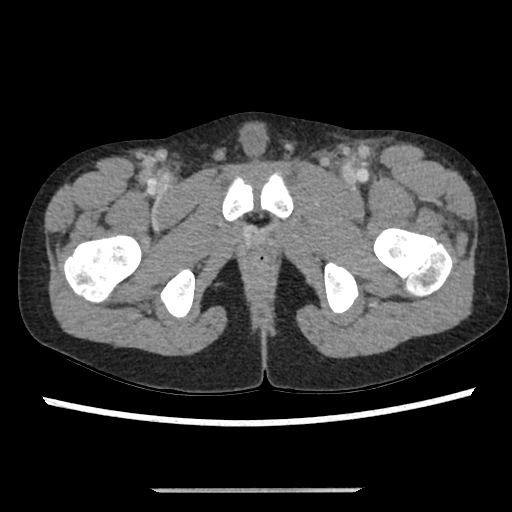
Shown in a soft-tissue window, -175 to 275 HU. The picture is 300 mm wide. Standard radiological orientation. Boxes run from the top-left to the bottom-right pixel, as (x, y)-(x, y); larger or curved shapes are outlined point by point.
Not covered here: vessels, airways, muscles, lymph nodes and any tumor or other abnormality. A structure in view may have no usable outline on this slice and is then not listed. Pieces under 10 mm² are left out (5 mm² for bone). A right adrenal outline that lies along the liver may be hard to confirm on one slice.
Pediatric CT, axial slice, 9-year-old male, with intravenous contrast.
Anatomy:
Rectum at (248, 251)-(271, 274); 1.6 cm². Prostate at (248, 232)-(268, 250); 1.1 cm². Right proximal femur at outline (116, 235) (132, 237) (141, 250) (141, 260) (135, 270) (120, 281) (106, 298) (97, 302) (85, 299) (70, 286) (64, 273) (64, 262) (79, 244); 12.6 cm². The left proximal femur is at outline (391, 227) (431, 236) (441, 242) (447, 250) (453, 262) (451, 271) (444, 282) (432, 293) (421, 297) (410, 295) (406, 290) (404, 278) (384, 264) (375, 254) (374, 241) (386, 228); 12.6 cm². The other bones are at (160, 269)-(194, 317); (222, 178)-(253, 220); (260, 174)-(293, 218); (324, 263)-(358, 312). Skin surface: outline (244, 112) (280, 114) (356, 130) (413, 132) (438, 140) (460, 153) (486, 183) (497, 206) (510, 253) (510, 298) (496, 324) (471, 343) (405, 379) (347, 393) (303, 393) (269, 385) (228, 395) (190, 395) (145, 389) (95, 371) (37, 341) (27, 329) (20, 312) (18, 257) (26, 217) (48, 177) (71, 157) (96, 146) (160, 138).